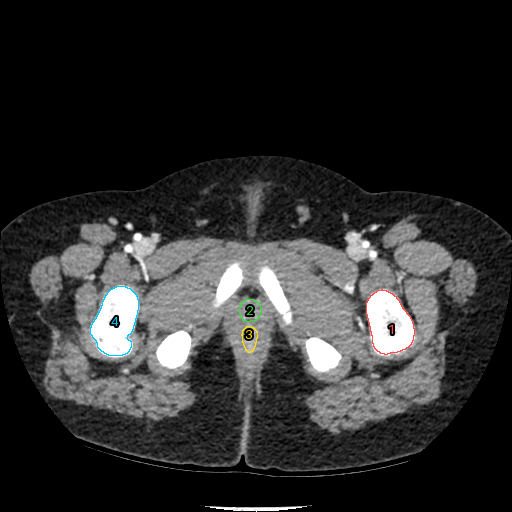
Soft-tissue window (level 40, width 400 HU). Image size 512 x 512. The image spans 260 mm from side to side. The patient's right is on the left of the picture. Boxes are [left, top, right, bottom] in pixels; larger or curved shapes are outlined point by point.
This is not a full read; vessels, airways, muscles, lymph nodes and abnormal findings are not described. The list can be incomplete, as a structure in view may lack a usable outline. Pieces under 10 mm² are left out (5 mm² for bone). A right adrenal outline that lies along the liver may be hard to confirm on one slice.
Axial CT image, 4-year-old boy, contrast-enhanced.
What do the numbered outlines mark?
1: left proximal femur
2: prostate
3: rectum
4: right proximal femur
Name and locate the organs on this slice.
Right proximal femur at outline 116,286 125,286 136,294 138,310 133,329 127,336 131,341 129,351 122,355 108,355 97,347 96,341 90,334 90,327 105,295. Prostate at outline 246,299 253,299 257,301 260,305 261,312 259,317 255,320 246,321 240,317 239,307 240,304. Rectum: [241, 326, 257, 352]. Gonad (testis): [297, 205, 310, 217]. The left proximal femur is at outline 381,289 396,296 410,316 414,328 413,340 408,347 387,354 380,353 374,348 366,314 366,302 368,298 374,292. Other bones at outline 178,331 184,331 189,335 191,339 190,348 185,361 177,367 170,368 160,363 157,358 156,351 160,344 169,335; outline 235,263 241,270 241,283 233,293 225,300 218,305 215,305 218,284 226,270; outline 265,267 271,270 275,275 289,305 288,311 291,313 291,320 288,323 285,321 283,315 278,311 268,297 259,281 260,273 262,269; outline 311,337 316,337 329,344 341,356 337,365 326,371 319,371 312,365 309,360 305,343. The skin surface is at outline 251,155 285,156 312,162 369,190 420,192 457,200 480,210 510,231 510,300 489,358 457,412 414,453 373,465 307,472 153,461 100,447 77,436 54,412 34,382 1,300 1,228 25,211 51,200 86,192 141,188 194,164.